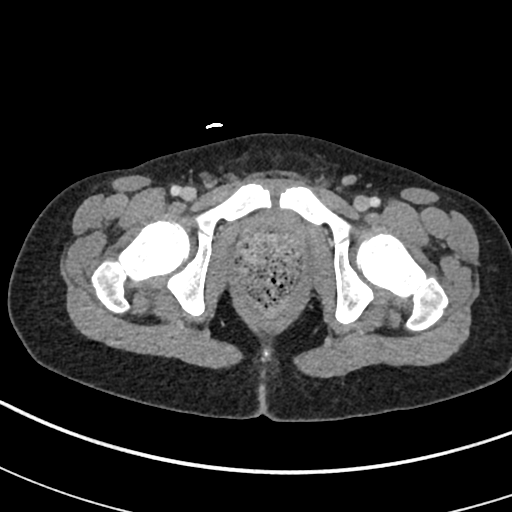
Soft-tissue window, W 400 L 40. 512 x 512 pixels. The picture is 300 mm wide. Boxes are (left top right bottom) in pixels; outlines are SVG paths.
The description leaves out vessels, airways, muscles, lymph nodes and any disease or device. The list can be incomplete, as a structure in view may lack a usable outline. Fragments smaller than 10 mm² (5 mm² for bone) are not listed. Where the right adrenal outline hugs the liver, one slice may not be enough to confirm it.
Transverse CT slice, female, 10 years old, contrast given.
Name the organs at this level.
Rectum, right proximal femur and left proximal femur.
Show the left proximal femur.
Outline M379 233L390 234L399 240L425 275L433 277L438 282L447 297L448 303L443 314L425 329L413 330L405 324L413 312V293L407 297L396 295L368 280L357 266L356 253L360 243Z.
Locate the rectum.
Outline M266 224L285 226L297 232L310 254L307 281L300 297L284 316L274 322L263 320L248 306L235 285L232 272L233 255L241 235L250 228Z.
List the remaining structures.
Right proximal femur: outline M156 221H174L182 227L189 241L188 256L183 263L168 273L155 274L139 281L132 280L128 275L123 281V297L130 307L124 312L116 313L100 300L91 277L102 262L116 261L119 254L140 231Z
Other bones: outline M248 184L260 185L266 189L269 192L271 205L255 208L234 220H227L223 217L217 220L211 235V253L203 284L204 310L199 315H192L182 307L167 286L168 281L182 271L196 256L199 246L198 236L203 232L197 218Z; outline M292 187L307 188L326 208L349 226L347 236L342 240L343 242L348 241L349 265L373 295L361 313L349 323H342L335 316L337 287L334 267L335 242L332 229L327 222L315 224L293 209L280 206V195Z
Outer skin contour: outline M269 132L320 138L402 166L471 197L492 215L510 237L511 244L510 375L472 393L425 407L339 421L288 425L267 419H209L144 407L62 377L30 356L10 320L8 285L30 228L53 198L75 182L100 172L128 168L218 140Z